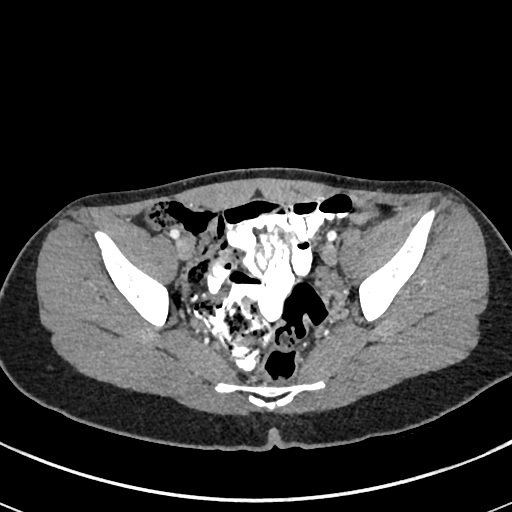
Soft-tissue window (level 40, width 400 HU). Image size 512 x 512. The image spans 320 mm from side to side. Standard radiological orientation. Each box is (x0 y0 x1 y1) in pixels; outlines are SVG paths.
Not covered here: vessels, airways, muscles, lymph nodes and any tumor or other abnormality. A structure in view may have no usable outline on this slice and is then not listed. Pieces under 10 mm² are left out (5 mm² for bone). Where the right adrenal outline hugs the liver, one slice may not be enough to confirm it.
Axial CT, female, 16 years old, contrast given.
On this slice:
Small intestine at outline M337 193L355 197L351 209L342 219L325 220L313 235L307 278L298 280L285 296L279 316L270 330L269 346L259 363L250 373L241 372L228 360L211 331L192 313L185 274L195 260L194 243L204 237L221 208L256 198L283 203L319 201Z. Large intestine: outline M167 198L179 200L185 205L193 208L212 210L217 215L209 221L203 236L198 240L190 239L177 228L153 230L144 222L142 218L143 213L155 202Z; outline M317 266H326L340 275L343 296L341 310L321 325L312 327L292 349L288 351L270 349L272 328L281 315L288 294L299 281L307 280Z; outline M360 199L372 202L377 207L379 212L376 218L363 225H357L353 223L348 217L356 202Z. Rectum: outline M273 350L280 352H290L292 350H296L299 353L297 359V374L295 379L291 383L278 386H268L258 381L255 373L256 368L260 364L264 353Z. Bones at outline M98 231L107 235L132 265L160 283L167 290V315L161 326H156L144 318L117 288L105 266L101 248L95 236Z; outline M319 381L323 382V387L311 390L303 389L297 392L286 404L281 406L276 404L272 408H269L267 406H258L251 402L249 400V397L253 396L266 403H274L279 399L284 398L291 392L284 391L276 395H263L255 391L243 389H235L227 392H220L216 390V387L220 383L236 386L279 388L303 384H314Z; outline M432 210L434 212L433 218L422 256L416 268L386 309L375 319H366L359 297L361 283L397 253L420 218Z. Skin surface: outline M265 167L302 168L371 180H428L448 185L471 201L511 248L510 378L434 421L394 435L325 449L217 451L150 443L83 425L35 402L1 372V280L26 243L64 207L91 194L149 188L211 172Z.